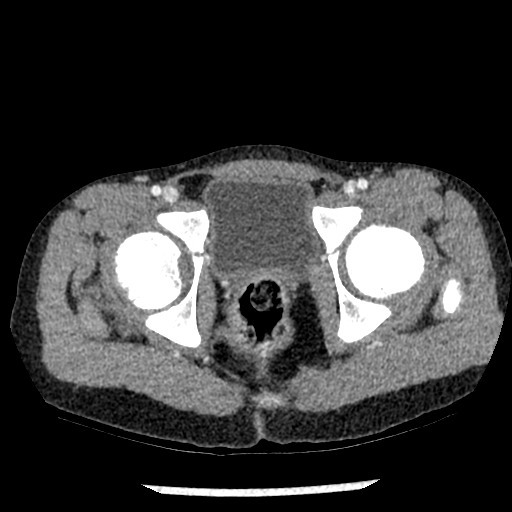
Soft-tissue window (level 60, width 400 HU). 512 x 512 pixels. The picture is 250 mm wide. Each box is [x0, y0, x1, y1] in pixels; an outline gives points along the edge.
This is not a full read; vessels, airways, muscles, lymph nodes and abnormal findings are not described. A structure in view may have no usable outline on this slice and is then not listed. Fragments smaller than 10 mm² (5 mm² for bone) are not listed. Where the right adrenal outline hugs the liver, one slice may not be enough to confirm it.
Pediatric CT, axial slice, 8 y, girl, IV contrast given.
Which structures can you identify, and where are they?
Urinary bladder: outline 236,176 294,180 311,186 314,194 311,220 321,244 321,254 306,280 296,280 278,266 251,268 242,276 233,278 218,278 213,274 212,222 204,190 212,180; about 24.2 cm² on this slice
Rectum: outline 263,278 277,280 285,288 290,300 290,322 287,335 275,350 263,357 254,357 242,352 233,343 228,329 228,309 247,286; about 9.4 cm² on this slice
Uterus and cervix: outline 264,268 283,269 289,275 289,278 286,280 282,280 272,276 261,276 253,279 241,288 234,289 232,287 234,280 245,276 250,270; about 1.4 cm² on this slice
Right femoral head: outline 141,231 160,232 169,237 180,249 177,263 182,280 181,292 172,303 161,309 143,309 132,304 122,293 116,277 114,268 116,249 127,236; about 10.6 cm² on this slice
Left femoral head: outline 375,223 402,228 410,233 418,242 424,261 423,274 414,285 402,293 385,298 372,298 362,293 350,280 345,266 345,250 348,243 363,229; [442, 277, 462, 313]; about 12.7 cm² on this slice
Other bones: outline 198,210 206,213 209,224 200,253 203,263 195,294 195,321 199,343 194,347 189,347 176,343 149,328 146,321 156,310 179,303 190,290 194,277 193,253 181,238 158,221 158,216 167,212; outline 316,206 326,208 355,206 361,211 358,222 336,249 337,271 342,285 354,297 381,304 390,313 375,329 355,341 345,341 338,334 340,323 338,292 328,261 326,245 312,220 312,211
Outer skin contour: outline 255,144 288,146 349,161 425,165 457,177 484,198 510,241 510,301 491,354 474,386 463,397 440,410 367,437 332,443 263,444 238,449 195,447 144,437 78,417 50,403 32,378 12,329 12,308 22,259 43,217 69,194 100,178 166,166 225,148